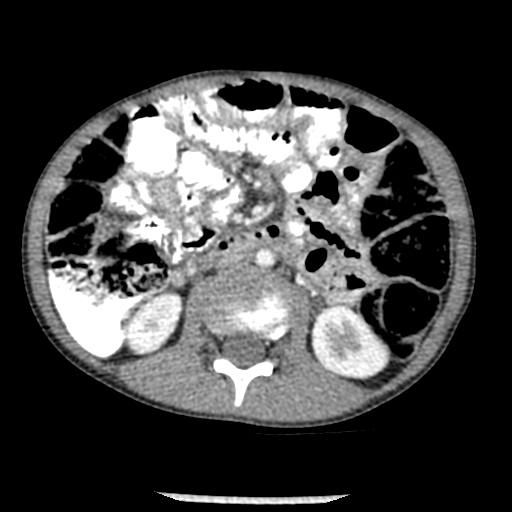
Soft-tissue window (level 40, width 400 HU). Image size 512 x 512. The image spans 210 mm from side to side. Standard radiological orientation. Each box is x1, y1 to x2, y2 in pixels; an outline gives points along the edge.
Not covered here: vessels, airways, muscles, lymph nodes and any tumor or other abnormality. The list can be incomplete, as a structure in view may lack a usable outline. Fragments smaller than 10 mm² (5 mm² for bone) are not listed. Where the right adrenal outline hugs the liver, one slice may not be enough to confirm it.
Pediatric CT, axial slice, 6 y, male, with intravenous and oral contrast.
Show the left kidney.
Outline [338, 305, 350, 308, 388, 350, 389, 358, 385, 366, 369, 377, 354, 378, 332, 372, 322, 365, 314, 352, 312, 331, 317, 316, 324, 309].
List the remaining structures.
Spinal canal: outline [236, 333, 251, 334, 258, 337, 263, 342, 265, 348, 264, 355, 254, 365, 249, 367, 239, 367, 232, 364, 224, 356, 222, 352, 222, 345, 224, 341, 229, 336]
Duodenum: outline [266, 222, 278, 222, 286, 228, 297, 247, 296, 251, 291, 256, 282, 259, 268, 245, 264, 244, 253, 249, 237, 251, 220, 257, 205, 258, 220, 239]
Small intestine: outline [240, 78, 273, 79, 339, 96, 386, 117, 400, 129, 399, 136, 381, 156, 376, 180, 361, 192, 357, 202, 356, 228, 374, 280, 351, 305, 326, 302, 295, 267, 294, 257, 300, 250, 300, 244, 284, 222, 287, 195, 263, 167, 246, 155, 234, 153, 224, 164, 245, 187, 248, 196, 213, 240, 191, 254, 193, 272, 181, 287, 174, 286, 174, 269, 164, 247, 132, 227, 110, 201, 109, 191, 126, 156, 134, 127, 133, 111, 137, 106]
Large intestine: outline [126, 110, 131, 116, 131, 126, 122, 164, 105, 192, 118, 217, 160, 249, 173, 278, 165, 288, 135, 307, 116, 352, 109, 357, 100, 357, 73, 337, 58, 313, 48, 279, 45, 226, 54, 191, 74, 156, 108, 121]; outline [403, 137, 410, 139, 424, 155, 447, 205, 453, 231, 453, 269, 439, 314, 412, 357, 402, 362, 359, 314, 356, 303, 379, 282, 360, 230, 360, 206, 367, 191, 377, 183, 387, 152]
Right kidney: outline [166, 292, 175, 292, 181, 298, 181, 311, 173, 332, 159, 348, 153, 351, 148, 353, 131, 352, 126, 342, 126, 329, 131, 318, 146, 302]
Bones: outline [217, 359, 225, 359, 241, 370, 246, 370, 258, 363, 267, 361, 272, 365, 272, 371, 268, 376, 258, 375, 251, 379, 246, 386, 240, 404, 237, 406, 234, 404, 236, 396, 235, 385, 233, 380, 227, 374, 217, 372, 214, 369, 213, 364]; outline [274, 295, 281, 303, 280, 307, 285, 309, 286, 314, 280, 321, 277, 321, 272, 324, 266, 324, 265, 330, 252, 329, 247, 325, 240, 327, 238, 324, 241, 325, 243, 322, 238, 317, 232, 317, 238, 311, 255, 311, 258, 308, 259, 303, 262, 302, 264, 298, 271, 298]; x1=269 y1=325 x2=286 y2=339
Skin surface: outline [205, 70, 230, 70, 253, 75, 292, 73, 347, 84, 429, 129, 447, 147, 461, 172, 471, 203, 476, 235, 475, 277, 469, 303, 449, 343, 429, 370, 406, 390, 366, 413, 332, 425, 296, 429, 203, 420, 169, 413, 127, 397, 76, 367, 48, 339, 32, 311, 22, 274, 22, 230, 30, 197, 49, 160, 73, 133, 100, 112, 156, 84]